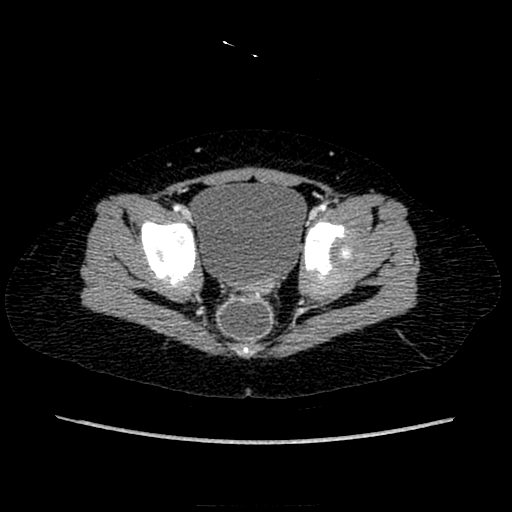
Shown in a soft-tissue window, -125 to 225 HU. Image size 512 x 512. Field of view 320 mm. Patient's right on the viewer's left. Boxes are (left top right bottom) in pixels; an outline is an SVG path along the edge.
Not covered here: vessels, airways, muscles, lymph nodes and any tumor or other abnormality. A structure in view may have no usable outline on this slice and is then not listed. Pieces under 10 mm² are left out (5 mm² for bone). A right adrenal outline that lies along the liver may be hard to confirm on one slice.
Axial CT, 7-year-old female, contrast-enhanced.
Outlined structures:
Urinary bladder: outline M238 183L282 186L299 193L305 201L297 259L283 277L267 285L239 286L218 279L208 272L202 259L191 202L207 188Z; 38.3 cm². The rectum is at (216 296 273 340); 8.2 cm². The bones are at outline M146 222L159 225L184 224L190 231L194 246V263L193 268L181 280L173 284L168 275L164 278H159L150 267L141 238L142 227Z; (305 222 343 275). The skin surface is at outline M236 129L295 132L351 150L385 169L415 199L459 222L477 236L497 266L499 297L449 359L436 367L393 379L306 397L235 399L190 395L95 373L42 355L16 336L6 311L4 291L15 265L42 232L70 215L92 186L119 166L185 138Z.